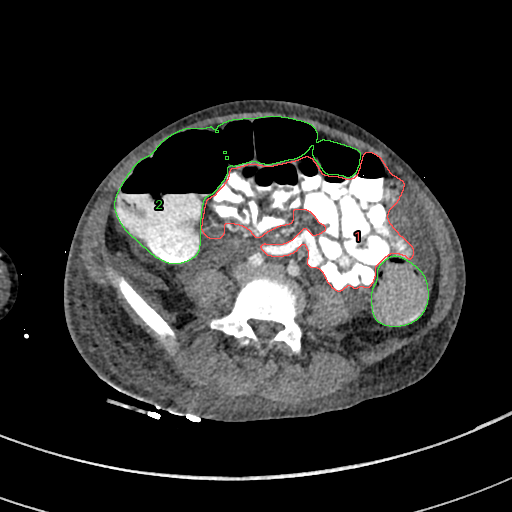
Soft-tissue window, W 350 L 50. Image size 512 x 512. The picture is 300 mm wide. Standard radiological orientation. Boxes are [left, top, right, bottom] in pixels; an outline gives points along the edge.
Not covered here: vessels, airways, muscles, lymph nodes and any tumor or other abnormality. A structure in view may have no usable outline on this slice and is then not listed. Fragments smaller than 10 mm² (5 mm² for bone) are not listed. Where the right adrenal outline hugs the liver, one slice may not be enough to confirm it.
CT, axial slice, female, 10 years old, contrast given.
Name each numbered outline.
1: small intestine
2: large intestine
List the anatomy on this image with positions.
Large intestine: outline 264,116 307,122 315,128 317,142 330,140 357,149 360,159 356,172 350,177 325,173 312,155 312,145 294,159 272,164 251,161 229,166 224,180 203,201 199,250 194,257 181,263 168,263 155,257 124,229 114,208 116,194 132,167 161,141 185,128 211,126 215,129 228,120; outline 394,255 415,265 424,275 428,289 427,304 422,314 411,323 400,326 389,326 378,322 373,315 371,305 371,292 377,278 377,269 385,259. The small intestine is at outline 365,152 379,156 389,171 403,181 401,195 387,217 413,248 410,259 398,253 386,256 375,267 375,276 369,287 353,288 348,285 340,291 335,290 318,268 307,264 308,251 304,244 283,256 267,255 261,249 264,243 285,243 303,228 313,235 323,231 325,227 305,209 295,209 291,223 278,226 260,237 233,223 224,225 220,238 209,238 201,229 206,200 224,184 231,168 247,164 272,166 308,156 323,174 350,179 357,174. The bones are at outline 122,282 125,282 167,324 171,330 171,333 157,332 138,314 123,294 120,287 120,284; outline 255,280 267,280 284,286 293,297 293,320 300,331 297,350 294,350 284,341 276,339 278,333 284,328 278,321 248,319 247,324 254,336 245,343 242,343 234,335 212,326 214,321 220,320 232,312 240,292. Skin surface at [1, 250, 17, 316]; outline 241,100 303,104 353,122 401,158 429,188 447,214 463,255 463,302 445,350 435,365 416,382 388,395 320,415 244,423 216,422 193,414 182,415 108,386 76,348 66,324 64,276 76,226 91,196 106,176 148,139 195,112.